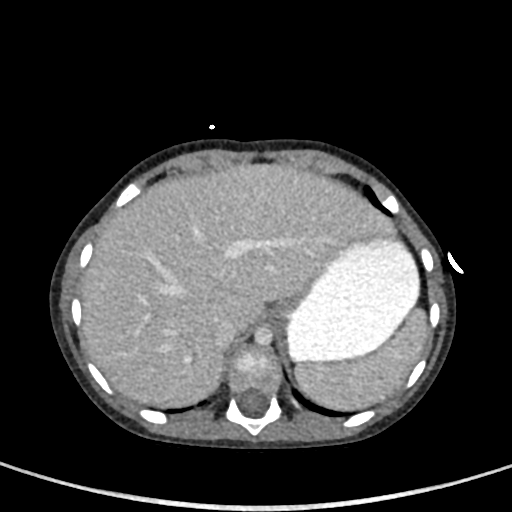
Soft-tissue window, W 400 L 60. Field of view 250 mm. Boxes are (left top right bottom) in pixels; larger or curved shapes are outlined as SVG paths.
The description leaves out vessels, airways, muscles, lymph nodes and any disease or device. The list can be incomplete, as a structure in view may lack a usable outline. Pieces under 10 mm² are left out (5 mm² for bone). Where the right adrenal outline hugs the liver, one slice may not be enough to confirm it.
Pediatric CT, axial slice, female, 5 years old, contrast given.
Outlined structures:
The liver is at outline M248 164L288 166L342 182L387 218L395 226L397 237L366 239L339 250L294 294L267 303L225 350L219 384L202 400L168 407L147 404L124 394L95 362L84 334L83 289L96 248L115 216L154 186L173 178Z; about 106.6 cm² on this slice. The spinal canal is at outline M249 387H253L261 391L267 398L268 407L260 417H250L244 415L238 406V399L240 395L245 389Z. Esophagus at (271 300 291 317). Stomach at outline M383 238L400 243L417 268L419 295L403 320L378 347L359 357L294 360L290 355L284 322L292 311L290 300L338 253Z; about 28.3 cm² on this slice. Spleen: outline M414 308L421 309L426 319L421 352L402 383L385 399L359 408L335 409L316 401L296 381L294 367L297 363L344 362L372 353L394 333Z; about 15.1 cm² on this slice. Left lung at (367 190 380 206). Skeleton at (72 301 80 322); (80 245 91 265); (89 365 109 390); (117 185 138 205); (142 410 165 423); outline M272 400H275L279 407V415L276 419L266 424L258 432L254 434L251 433L241 424L230 420L227 416L228 408L230 404L233 402L240 413L246 418H261L269 409Z; (346 412 371 425); (384 196 397 211); (409 362 424 384); (422 250 431 269); (430 305 439 323). Outer skin contour: outline M208 138L306 139L352 152L385 175L422 218L442 248L450 265L455 291V326L449 350L421 399L378 434L353 442L294 448H232L140 438L105 415L74 377L56 340L49 306L54 268L69 237L89 210L134 165L170 146Z.